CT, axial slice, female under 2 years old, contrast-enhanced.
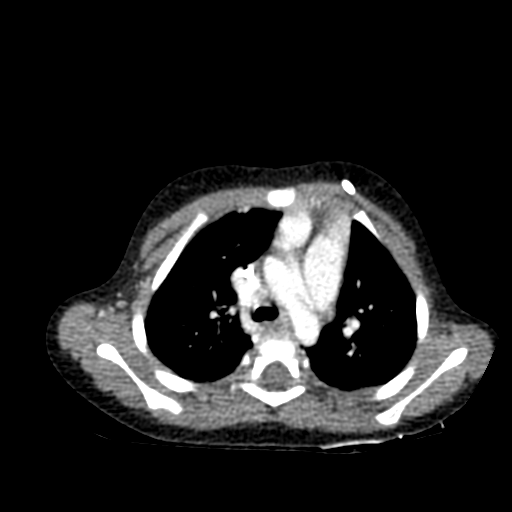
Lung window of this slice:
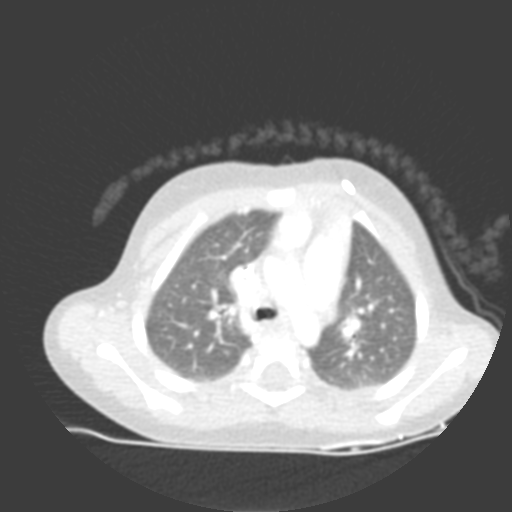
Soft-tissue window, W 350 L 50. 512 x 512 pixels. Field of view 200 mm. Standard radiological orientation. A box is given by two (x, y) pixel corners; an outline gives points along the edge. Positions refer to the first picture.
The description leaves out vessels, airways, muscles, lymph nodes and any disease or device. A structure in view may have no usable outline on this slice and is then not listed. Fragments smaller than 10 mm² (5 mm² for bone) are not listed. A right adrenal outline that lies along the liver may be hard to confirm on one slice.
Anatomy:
| Organ or tissue | Where |
|---|---|
| Right lung | outline (253, 208) (270, 212) (276, 221) (266, 249) (256, 259) (234, 269) (229, 277) (236, 299) (229, 314) (237, 317) (249, 336) (251, 346) (239, 363) (221, 377) (202, 381) (183, 377) (162, 363) (148, 344) (145, 320) (152, 297) (187, 245) (203, 228) (230, 212) (245, 213) |
| Esophagus | (257, 318)-(286, 332) |
| Spinal canal | (263, 364)-(287, 388) |
| Left lung | outline (355, 224) (371, 234) (407, 283) (413, 296) (415, 340) (409, 357) (388, 379) (340, 386) (318, 375) (309, 350) (318, 343) (322, 331) (339, 316) (338, 303) (346, 282) with a hole (368, 303) (373, 303) (374, 308) (359, 316) (362, 322) (356, 337) (359, 347) (350, 358) (345, 353) (348, 346) (340, 337) (337, 325) (353, 307) (364, 307) |
| Bones | outline (103, 343) (108, 343) (117, 351) (128, 368) (138, 379) (148, 387) (175, 401) (179, 405) (181, 410) (177, 413) (174, 413) (163, 407) (155, 409) (149, 407) (142, 391) (132, 377) (120, 365) (110, 359) (100, 356) (97, 353) (98, 346); (134, 322)-(143, 346); outline (200, 215) (204, 218) (204, 220) (183, 241) (173, 263) (159, 283) (154, 287) (154, 281) (160, 269) (169, 257) (180, 246) (184, 234) (187, 232); (156, 370)-(192, 391); outline (245, 383) (252, 383) (266, 392) (285, 392) (296, 386) (302, 386) (304, 390) (297, 396) (274, 406) (262, 401) (246, 391) (241, 386); outline (286, 338) (293, 344) (293, 357) (297, 360) (297, 368) (299, 375) (297, 377) (294, 377) (286, 365) (279, 360) (274, 360) (268, 363) (263, 368) (258, 377) (252, 379) (251, 371) (254, 367) (255, 360) (257, 357) (262, 355) (259, 346) (268, 339) (283, 340); (270, 190)-(293, 204); (356, 212)-(373, 230); outline (462, 347) (465, 348) (467, 351) (462, 361) (457, 365) (443, 371) (419, 393) (416, 394) (404, 406) (399, 417) (395, 422) (385, 424) (380, 422) (376, 418) (379, 414) (387, 411) (414, 392) (435, 372) (454, 350); (376, 367)-(413, 399); (417, 299)-(426, 335) |
| Skin surface | outline (326, 159) (348, 160) (366, 166) (400, 192) (423, 228) (452, 297) (495, 330) (497, 339) (479, 380) (454, 414) (423, 437) (388, 447) (341, 447) (326, 453) (180, 448) (162, 445) (119, 423) (86, 401) (61, 378) (50, 362) (44, 342) (51, 313) (64, 299) (96, 286) (114, 271) (138, 218) (164, 185) (185, 172) (214, 164) (284, 166) |